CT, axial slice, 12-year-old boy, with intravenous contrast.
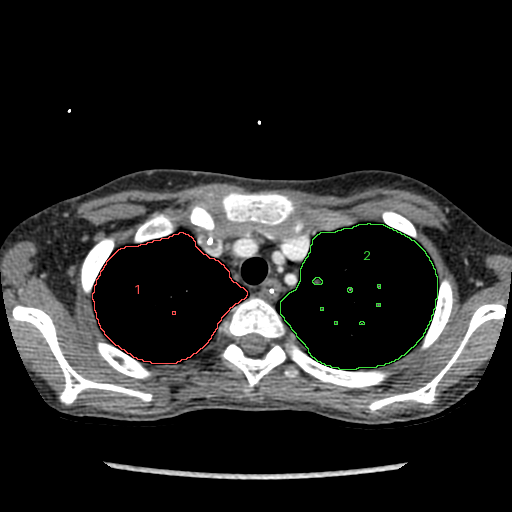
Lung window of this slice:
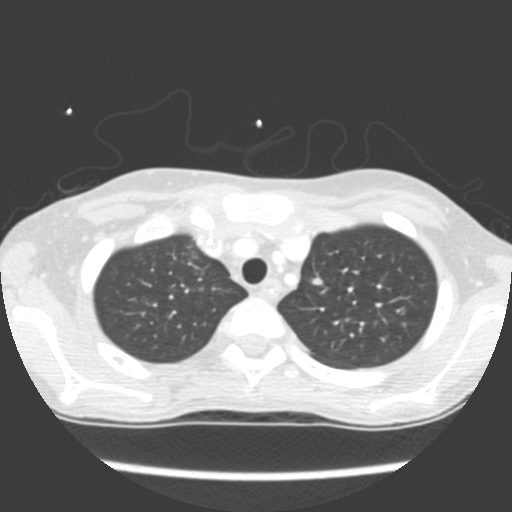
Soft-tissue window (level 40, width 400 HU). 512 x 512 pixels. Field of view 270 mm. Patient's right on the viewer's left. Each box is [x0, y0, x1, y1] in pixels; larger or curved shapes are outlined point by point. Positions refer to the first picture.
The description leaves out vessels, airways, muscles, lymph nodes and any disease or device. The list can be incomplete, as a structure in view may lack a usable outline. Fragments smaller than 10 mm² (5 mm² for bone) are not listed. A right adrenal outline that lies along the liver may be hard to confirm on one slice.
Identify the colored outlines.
1: right lung
2: left lung
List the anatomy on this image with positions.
| Organ or tissue | Where |
|---|---|
| Right lung | outline 179,232 191,236 204,254 223,264 231,279 243,287 247,295 221,318 211,338 196,353 176,363 151,363 133,357 104,334 96,318 92,293 100,271 118,249 167,238 |
| Spinal canal | [242, 334, 265, 353] |
| Esophagus | [261, 278, 280, 299] |
| Left lung | outline 367,223 392,228 414,240 425,251 437,276 437,298 423,336 404,355 376,367 339,369 310,355 280,314 280,301 296,288 300,268 317,234 |
| Bones | outline 17,306 39,309 50,318 61,354 67,364 78,375 96,383 110,384 150,394 151,398 147,401 138,396 124,392 87,387 79,391 71,402 67,403 63,401 61,396 66,386 64,372 39,329 28,321 14,318 13,310; outline 104,240 111,240 113,243 113,247 99,269 90,288 87,291 84,289 82,285 82,268 89,253 100,242; outline 101,343 107,344 133,359 147,372 147,375 143,377 134,377 117,370 100,353 98,346; [135, 216, 171, 241]; [191, 207, 212, 229]; [224, 194, 291, 224]; outline 232,344 241,350 245,358 263,360 275,346 280,347 285,357 281,362 270,369 254,384 251,385 244,372 224,357 224,352; [229, 299, 284, 337]; outline 294,349 297,349 315,362 334,370 345,372 375,372 382,374 383,376 378,382 361,387 350,387 339,385 329,381 324,381 306,371 293,359 292,351; outline 487,304 499,304 503,306 504,313 502,317 486,320 471,333 455,361 437,382 434,389 434,398 431,402 425,403 415,399 408,399 393,401 373,410 370,408 370,406 376,401 395,395 415,392 432,381 448,364 459,348 466,335 474,313 478,308; outline 386,212 392,212 405,218 413,226 415,230 415,235 410,235 387,224 383,218 383,215; outline 443,282 446,282 451,290 452,304 450,313 439,335 428,346 425,347 425,339 434,318 438,302 438,295 440,287 |
| Skin surface | outline 151,169 197,170 264,179 313,179 352,171 382,170 414,178 438,191 511,246 510,302 491,355 476,384 462,399 436,415 380,425 350,423 294,411 205,410 144,422 78,417 58,411 45,400 30,376 1,301 1,239 22,221 53,204 121,176 |